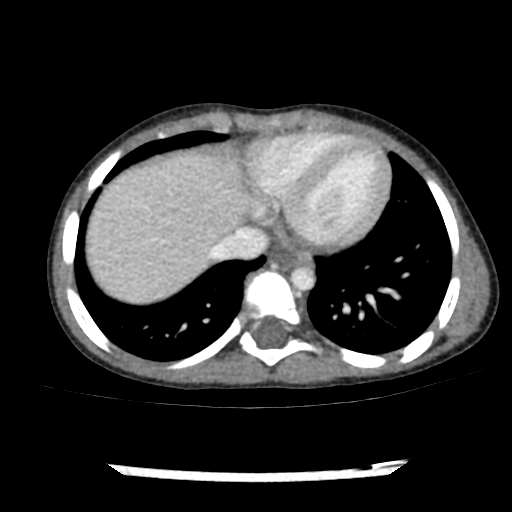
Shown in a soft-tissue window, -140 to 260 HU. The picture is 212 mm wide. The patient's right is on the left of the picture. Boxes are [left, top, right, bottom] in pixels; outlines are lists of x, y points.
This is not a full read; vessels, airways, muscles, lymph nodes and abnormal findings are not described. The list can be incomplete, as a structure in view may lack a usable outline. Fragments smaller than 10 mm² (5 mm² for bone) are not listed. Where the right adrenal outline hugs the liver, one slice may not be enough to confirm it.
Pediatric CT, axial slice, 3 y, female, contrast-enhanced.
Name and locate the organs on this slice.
Vertebral canal: [252, 316, 286, 347]
Right lung: outline 85,219 82,250 89,276 106,297 125,305 144,307 164,302 212,267 226,261 259,259 261,263 244,276 239,309 216,339 185,357 150,359 113,342 98,326 80,295 76,266; outline 188,132 213,133 218,135 220,139 205,141 185,147 177,147 149,155 143,159 131,163 111,176 117,164 125,156 140,146 149,142 164,140
Left lung: outline 392,154 423,181 435,202 449,243 449,278 431,320 411,340 395,348 360,351 325,335 310,316 308,300 318,283 318,268 357,248 382,217 392,198 with a hole 379,279 398,287 404,295 402,302 376,295 380,312 402,332 398,334 387,326 366,305 366,319 361,325 370,341 366,342 356,330 350,331 351,340 344,338 342,334 349,321 342,316 333,322 331,315 326,313 329,303 332,301 336,305 335,310 344,299 353,305 365,291 371,291 378,285
Heart: outline 298,130 359,134 380,145 389,158 390,190 381,213 361,238 337,251 322,253 295,249 250,218 253,196 245,163 248,142 262,136
Esophagus: [272, 250, 303, 268]
Liver: outline 208,152 234,152 240,157 250,195 246,220 211,246 206,267 176,291 144,303 123,301 106,293 92,275 86,251 90,217 101,193 116,177 136,166 171,156
Bone: [62, 212, 78, 263]; outline 68,290 72,290 77,295 92,320 105,337 107,341 107,349 104,349 94,343 87,336 77,322 68,300; [88, 152, 119, 189]; outline 236,319 239,322 238,332 214,354 192,365 185,367 174,367 176,364 210,346 228,330; outline 245,333 249,334 254,341 255,345 262,350 281,349 292,340 306,343 312,348 300,349 282,357 273,364 269,365 262,359 252,355 244,349 240,340; [247, 272, 298, 323]; [342, 350, 384, 367]; [402, 332, 433, 362]; outline 430,181 436,184 441,190 453,212 457,225 459,240 458,248 455,252 442,213 429,186 428,183; [438, 278, 459, 327]
Body surface (skin): outline 199,103 251,107 305,103 346,106 373,114 420,143 439,162 457,188 485,240 495,267 498,301 483,335 458,355 418,373 381,382 320,389 175,389 131,379 87,357 62,328 48,289 48,247 60,206 78,174 113,141 156,114